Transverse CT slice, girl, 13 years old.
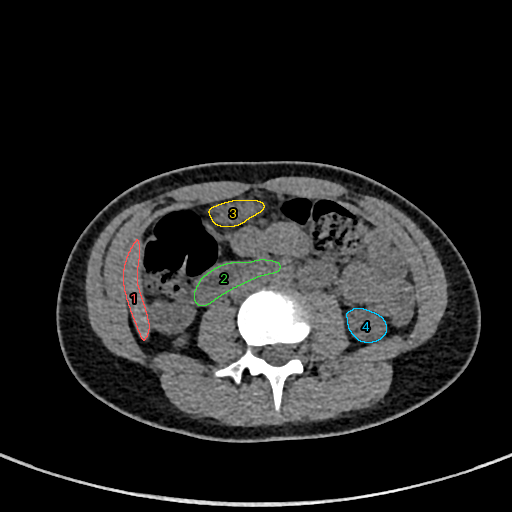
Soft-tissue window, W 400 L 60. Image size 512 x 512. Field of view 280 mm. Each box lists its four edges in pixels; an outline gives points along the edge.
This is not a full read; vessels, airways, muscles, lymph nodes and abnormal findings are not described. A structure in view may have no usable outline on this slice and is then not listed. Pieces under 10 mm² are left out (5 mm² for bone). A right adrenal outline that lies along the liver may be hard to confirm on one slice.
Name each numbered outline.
1: liver
2: duodenum
3: stomach
4: left kidney
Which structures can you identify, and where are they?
Liver: outline (136, 239) (139, 243) (137, 284) (149, 323) (148, 333) (144, 340) (140, 336) (130, 311) (123, 285) (124, 264) (128, 252)
Large intestine: outline (173, 210) (191, 210) (201, 215) (217, 234) (221, 251) (218, 260) (193, 286) (191, 298) (196, 314) (186, 326) (167, 335) (157, 331) (150, 321) (142, 283) (141, 253) (155, 222); outline (291, 197) (324, 198) (347, 206) (371, 224) (373, 235) (370, 242) (346, 263) (323, 259) (312, 251) (305, 229) (279, 212) (278, 206); left=389, top=305, right=415, bottom=326
Right kidney: left=172, top=332, right=189, bottom=349
Duodenum: outline (259, 259) (278, 262) (280, 268) (276, 272) (258, 276) (238, 285) (206, 305) (198, 305) (195, 302) (194, 291) (196, 286) (200, 279) (208, 272) (226, 263) (250, 262)
Stomach: left=208, top=200, right=264, bottom=226
Small intestine: outline (271, 220) (296, 224) (307, 240) (309, 252) (337, 267) (358, 259) (371, 245) (376, 230) (381, 229) (407, 264) (406, 279) (413, 285) (413, 300) (401, 309) (381, 313) (344, 298) (332, 286) (309, 288) (302, 285) (297, 276) (298, 259) (294, 255) (249, 257) (232, 249) (230, 239) (236, 229) (247, 225) (262, 228)
Left kidney: left=346, top=308, right=386, bottom=342
Skeleton: outline (248, 350) (255, 357) (262, 359) (274, 367) (283, 366) (293, 359) (299, 360) (302, 365) (303, 369) (300, 373) (291, 373) (285, 378) (282, 386) (279, 407) (277, 409) (274, 403) (273, 391) (270, 381) (263, 373) (253, 375) (249, 368) (245, 366) (241, 370) (238, 382) (231, 375) (216, 375) (217, 371) (237, 362) (246, 354); outline (262, 290) (285, 296) (294, 304) (293, 308) (298, 320) (309, 327) (304, 338) (293, 343) (276, 342) (263, 345) (249, 345) (247, 343) (239, 330) (238, 314) (248, 297)
Outer skin contour: outline (236, 161) (317, 162) (357, 172) (406, 198) (446, 234) (471, 274) (480, 306) (480, 330) (475, 351) (462, 373) (447, 388) (404, 415) (360, 431) (311, 439) (240, 443) (200, 439) (153, 427) (116, 411) (82, 386) (68, 367) (60, 347) (56, 304) (66, 262) (83, 230) (110, 201) (143, 180) (196, 164)